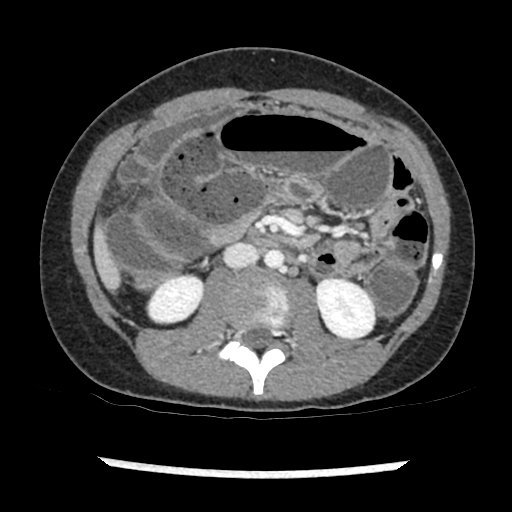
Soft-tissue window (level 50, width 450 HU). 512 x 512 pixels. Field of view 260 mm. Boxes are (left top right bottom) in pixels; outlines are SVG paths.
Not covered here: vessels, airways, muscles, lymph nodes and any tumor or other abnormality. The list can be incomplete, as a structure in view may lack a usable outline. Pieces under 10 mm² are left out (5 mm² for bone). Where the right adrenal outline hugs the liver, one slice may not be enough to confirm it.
CT, axial slice, girl, 10 years old, IV contrast given.
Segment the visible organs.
[{"structure": "spinal canal", "location": ["outline M258 328H262L268 331L272 336L269 344L260 348H256L250 345L246 338L247 332Z"]},
{"structure": "liver", "location": ["outline M98 223L101 225L103 230V236L107 251L115 263L119 275V284L113 289H109L106 287L95 263L94 231Z"]},
{"structure": "duodenum", "location": ["(246 237 280 248)"]},
{"structure": "small intestine", "location": ["outline M276 114L327 120L353 136L364 139L376 137L401 155L415 179L410 190L411 200L424 212L428 222L429 244L422 267L414 269L383 258L356 276L314 278L309 268L310 257L321 245L345 239L361 248L371 246L369 220L377 209L371 205L356 211H343L323 193L314 203L274 201L268 204L240 239L191 261H182L147 239L136 207L179 142L211 132L237 117Z with a hole M248 163L281 169L290 176L258 174L246 167Z"]},
{"structure": "large intestine", "location": ["outline M117 214L132 216L137 221L143 237L150 245L181 264L180 272L163 279L148 292L137 289L134 286V277L118 265L108 246L106 222L111 216Z", "outline M259 100H270L277 106L287 104L302 106L362 128L371 136L360 137L333 120L319 117L283 112L243 113L226 119L212 129L191 133L181 138L172 147L151 180L135 184L118 181L116 177L118 165L153 132L197 112Z", "outline M385 260L403 266L415 277L411 304L406 310L393 316H383L378 312L376 301L366 287V278L369 272L377 264Z"]},
{"structure": "right kidney", "location": ["outline M184 275L196 276L201 280L204 292L200 303L188 317L181 321L167 324L154 322L149 317L146 310L152 294L161 284Z"]},
{"structure": "left kidney", "location": ["outline M329 278L348 280L367 293L375 312L374 326L367 335L350 339L336 335L326 327L318 307L316 288L321 281Z"]},
{"structure": "skeleton", "location": ["outline M232 341H238L241 345L245 346L255 354L259 361L262 359L264 354L271 349L277 348L283 353V361L274 366L267 373L264 379L262 392L260 394L254 393L252 377L245 368L230 360L229 358L224 359L220 357L219 353Z", "(266 317 281 325)", "(270 288 287 310)", "(432 253 442 269)"]},
{"structure": "outer skin contour", "location": ["outline M237 47L296 50L330 60L377 82L403 99L425 120L459 173L469 201L474 236L473 280L465 315L442 360L424 377L391 396L338 409L284 413L185 407L137 399L106 389L88 378L68 357L52 331L41 294L40 238L48 196L70 150L103 110L138 84L184 60Z"]}]